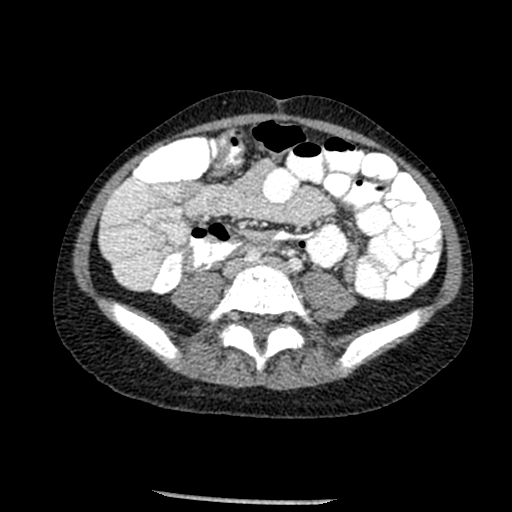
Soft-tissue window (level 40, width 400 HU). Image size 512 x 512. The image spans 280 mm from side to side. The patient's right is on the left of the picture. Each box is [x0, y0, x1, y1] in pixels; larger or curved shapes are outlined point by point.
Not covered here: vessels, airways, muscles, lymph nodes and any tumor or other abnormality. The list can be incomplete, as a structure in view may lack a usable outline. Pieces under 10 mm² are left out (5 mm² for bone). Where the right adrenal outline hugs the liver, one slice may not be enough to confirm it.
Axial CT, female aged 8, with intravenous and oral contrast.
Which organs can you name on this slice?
Small intestine and large intestine.
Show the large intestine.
Outline 236,126 244,131 246,155 243,167 233,175 160,182 143,181 133,175 134,169 144,158 176,139 191,135 212,136 225,128; outline 209,222 222,223 237,240 244,243 238,253 217,265 182,275 176,280 175,287 167,293 155,293 152,289 167,253 173,248 182,247 193,228; [342, 225, 360, 282].
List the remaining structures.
- Small intestine: outline 266,119 290,120 369,144 394,158 413,175 435,209 442,228 439,261 417,291 398,301 376,300 358,292 356,275 361,239 351,221 341,226 346,239 343,257 329,267 312,259 305,234 292,225 258,219 212,218 198,221 182,242 165,252 148,291 129,289 114,276 111,264 100,252 98,237 102,212 118,187 130,178 147,184 188,180 199,184 231,182 254,163 257,149 251,127
- Bones: outline 117,305 157,326 175,348 174,356 167,357 159,353 141,338 122,325 114,315 114,308; outline 256,266 271,268 285,276 305,312 304,316 289,309 279,313 260,313 232,308 223,311 213,319 210,317 234,284 236,277 245,270; outline 230,326 241,326 250,333 252,337 251,342 253,347 258,355 264,361 259,367 257,366 256,358 253,355 250,355 244,350 234,345 224,344 223,333 228,332 230,330; [266, 328, 302, 356]; outline 414,312 417,312 418,320 415,327 411,331 386,342 351,366 343,365 341,360 342,357 351,343 357,338 371,331 395,323
- Skin surface: outline 232,90 253,90 284,98 321,96 354,108 412,151 438,178 455,204 471,252 473,311 469,334 460,352 447,366 401,399 376,410 332,418 274,419 188,413 157,407 117,393 85,371 62,343 52,309 54,276 66,227 84,193 112,160 156,126 199,100